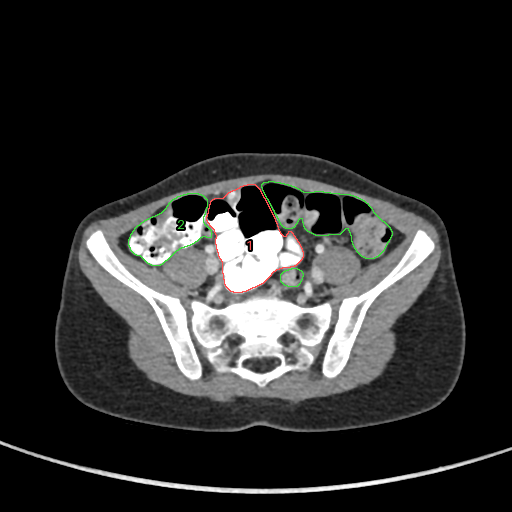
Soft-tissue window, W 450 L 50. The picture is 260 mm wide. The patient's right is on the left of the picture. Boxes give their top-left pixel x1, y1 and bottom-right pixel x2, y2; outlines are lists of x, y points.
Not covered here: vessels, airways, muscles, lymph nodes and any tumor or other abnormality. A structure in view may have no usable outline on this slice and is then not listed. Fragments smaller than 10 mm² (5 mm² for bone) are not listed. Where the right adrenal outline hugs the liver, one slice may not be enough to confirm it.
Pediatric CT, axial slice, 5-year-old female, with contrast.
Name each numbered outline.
1: small intestine
2: large intestine
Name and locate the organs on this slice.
Large intestine at outline [187, 193, 198, 193, 207, 199, 203, 221, 211, 230, 211, 237, 203, 236, 194, 243, 180, 248, 160, 265, 151, 265, 139, 255, 134, 254, 128, 245, 128, 239, 134, 228, 144, 220, 160, 213, 172, 199]; outline [268, 181, 288, 184, 304, 192, 323, 191, 356, 196, 368, 203, 390, 227, 392, 235, 378, 256, 365, 258, 354, 248, 347, 228, 340, 234, 315, 235, 304, 228, 301, 218, 294, 227, 285, 228, 280, 224, 262, 190, 261, 184]; x1=280 y1=268 x2=303 y2=286. The small intestine is at outline [247, 184, 255, 184, 260, 189, 280, 232, 284, 236, 288, 231, 293, 233, 302, 248, 303, 257, 294, 266, 277, 269, 263, 283, 246, 291, 233, 292, 224, 284, 222, 262, 215, 244, 216, 235, 206, 216, 212, 199, 222, 198]. Bones at outline [98, 230, 118, 261, 136, 279, 154, 291, 179, 300, 185, 310, 187, 330, 199, 362, 199, 377, 192, 379, 179, 368, 170, 343, 151, 304, 141, 294, 113, 276, 94, 257, 86, 242]; outline [254, 298, 276, 298, 302, 308, 324, 304, 331, 308, 329, 324, 320, 341, 312, 346, 311, 362, 290, 369, 263, 385, 233, 371, 221, 370, 214, 360, 209, 359, 209, 350, 199, 342, 192, 328, 194, 312, 191, 305, 194, 301, 219, 310] with a hole [286, 330, 301, 342, 281, 346, 276, 339] with a hole [232, 331, 241, 334, 245, 342, 238, 346, 224, 344, 221, 340] with a hole [252, 354, 276, 355, 282, 363, 271, 372, 256, 374, 241, 366, 242, 360]; outline [419, 230, 423, 231, 433, 242, 433, 249, 413, 269, 376, 296, 366, 310, 344, 366, 333, 377, 326, 376, 323, 372, 324, 359, 328, 344, 335, 331, 343, 300, 360, 296, 385, 278, 400, 262]. Skin surface at outline [235, 153, 304, 154, 322, 158, 413, 198, 437, 214, 449, 239, 465, 323, 461, 370, 442, 402, 406, 421, 348, 433, 317, 435, 253, 427, 222, 434, 194, 434, 112, 419, 86, 406, 69, 390, 56, 360, 55, 325, 66, 261, 80, 223, 101, 206, 142, 190, 192, 164].